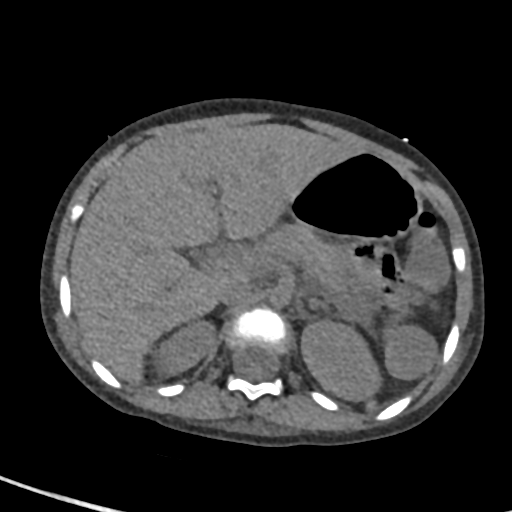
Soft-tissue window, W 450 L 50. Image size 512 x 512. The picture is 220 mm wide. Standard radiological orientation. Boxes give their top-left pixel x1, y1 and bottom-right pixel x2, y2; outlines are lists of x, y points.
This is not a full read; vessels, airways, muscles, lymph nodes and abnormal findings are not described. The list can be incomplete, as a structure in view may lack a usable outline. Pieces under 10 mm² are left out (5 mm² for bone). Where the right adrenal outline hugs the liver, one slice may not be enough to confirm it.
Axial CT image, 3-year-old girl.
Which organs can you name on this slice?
Liver, right kidney, spinal canal, pancreas, stomach, left kidney, small intestine and large intestine.
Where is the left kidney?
Outline [317, 320, 346, 324, 363, 338, 381, 372, 379, 389, 371, 398, 364, 401, 344, 399, 324, 389, 312, 376, 302, 356, 300, 344, 304, 328]; about 8.9 cm² on this slice.
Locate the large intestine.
Outline [385, 311, 403, 314, 408, 324, 426, 329, 435, 339, 438, 348, 437, 359, 433, 368, 423, 377, 407, 380, 389, 373, 383, 350, 382, 315]; outline [425, 209, 433, 210, 437, 216, 439, 234, 450, 261, 450, 276, 447, 284, 434, 295, 427, 295, 416, 289, 404, 274, 406, 253, 418, 220]; about 10.6 cm² on this slice.
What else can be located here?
Liver: outline [264, 125, 304, 130, 353, 144, 362, 150, 326, 163, 310, 173, 271, 225, 243, 251, 235, 279, 219, 301, 204, 314, 175, 325, 146, 346, 141, 355, 141, 384, 135, 385, 120, 378, 87, 353, 74, 311, 71, 257, 88, 208, 117, 166, 145, 142, 177, 134]; about 70.4 cm² on this slice
Right kidney: outline [197, 320, 211, 322, 216, 330, 216, 338, 211, 349, 202, 359, 184, 371, 160, 377, 156, 373, 151, 359, 155, 348, 160, 342, 179, 329]; about 4.5 cm² on this slice
Spinal canal: outline [246, 346, 262, 347, 269, 350, 275, 355, 277, 359, 277, 371, 272, 378, 261, 382, 252, 382, 240, 377, 234, 371, 233, 358, 240, 349]
Pancreas: outline [287, 225, 304, 227, 334, 253, 345, 273, 344, 293, 334, 293, 325, 289, 313, 270, 302, 264, 285, 263, 269, 274, 257, 278, 249, 277, 244, 273, 240, 263, 245, 253, 263, 237]; about 7.2 cm² on this slice
Stomach: outline [365, 152, 393, 165, 419, 194, 417, 216, 403, 236, 391, 241, 343, 237, 313, 229, 293, 216, 290, 204, 313, 174]; about 15.7 cm² on this slice
Small intestine: outline [345, 241, 393, 248, 402, 260, 404, 280, 423, 296, 411, 317, 401, 311, 382, 309, 375, 319, 378, 329, 376, 340, 361, 325, 338, 317, 333, 310, 334, 299, 344, 296, 348, 291, 349, 281, 341, 259]; about 9.5 cm² on this slice
Skeleton: x1=60 y1=277 x2=70 y2=315; x1=72 y1=206 x2=82 y2=219; x1=93 y1=361 x2=119 y2=386; x1=158 y1=385 x2=182 y2=396; outline [231, 379, 244, 380, 252, 385, 257, 385, 265, 382, 274, 383, 277, 380, 279, 380, 279, 393, 273, 394, 266, 392, 251, 399, 240, 389, 230, 389, 228, 387, 228, 384]; outline [256, 309, 269, 310, 280, 318, 283, 323, 284, 331, 282, 337, 276, 341, 270, 341, 264, 340, 261, 337, 247, 337, 237, 333, 236, 328, 238, 325, 237, 322, 239, 318, 246, 312, 251, 312]; x1=312 y1=392 x2=336 y2=409; x1=378 y1=398 x2=409 y2=419; x1=444 y1=326 x2=458 y2=361; x1=453 y1=248 x2=464 y2=269
Outer skin contour: outline [216, 98, 271, 99, 354, 116, 415, 147, 436, 166, 458, 194, 472, 222, 481, 255, 485, 300, 483, 334, 477, 356, 462, 382, 420, 423, 386, 437, 337, 445, 266, 447, 211, 439, 116, 409, 89, 390, 55, 350, 41, 313, 40, 274, 50, 223, 66, 187, 94, 151, 125, 126, 161, 110]